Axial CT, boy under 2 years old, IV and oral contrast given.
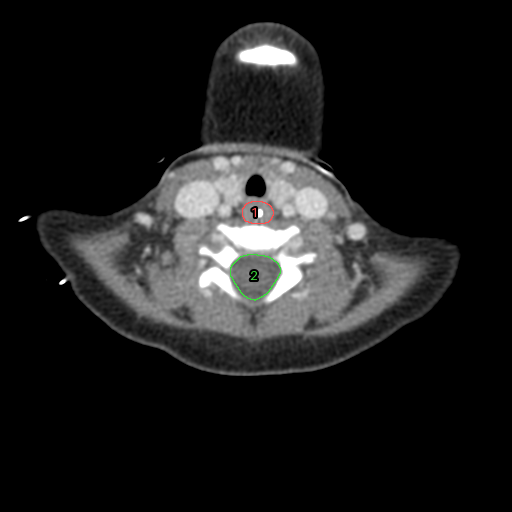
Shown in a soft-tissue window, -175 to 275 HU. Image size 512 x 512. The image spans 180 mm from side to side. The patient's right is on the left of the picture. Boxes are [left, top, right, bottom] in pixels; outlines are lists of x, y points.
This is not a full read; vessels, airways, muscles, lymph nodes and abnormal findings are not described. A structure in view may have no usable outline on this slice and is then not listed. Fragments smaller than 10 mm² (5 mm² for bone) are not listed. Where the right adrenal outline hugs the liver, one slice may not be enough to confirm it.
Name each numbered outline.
1: esophagus
2: spinal canal
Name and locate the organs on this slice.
Spinal canal: [230, 254, 280, 300]
Esophagus: [242, 201, 273, 223]
Bones: [199, 245, 238, 268]; [199, 267, 236, 297]; [217, 224, 299, 250]; [239, 45, 295, 65]; outline 282,251 286,255 293,257 298,257 309,253 315,255 312,261 302,262 297,265 301,273 301,278 296,284 275,299 267,301 267,296 274,288 282,274 280,263 276,258
Skin surface: outline 258,22 277,23 295,30 310,43 317,55 324,85 323,145 319,157 326,156 346,188 375,217 402,232 444,243 452,251 455,265 444,293 426,313 363,353 311,372 235,376 196,369 136,343 105,325 71,290 44,249 39,227 47,215 57,211 103,212 123,206 149,188 190,146 197,148 202,141 209,111 209,105 204,107 204,101 214,55 230,34